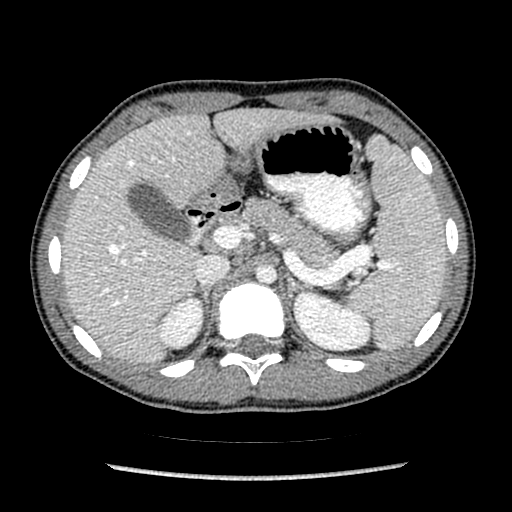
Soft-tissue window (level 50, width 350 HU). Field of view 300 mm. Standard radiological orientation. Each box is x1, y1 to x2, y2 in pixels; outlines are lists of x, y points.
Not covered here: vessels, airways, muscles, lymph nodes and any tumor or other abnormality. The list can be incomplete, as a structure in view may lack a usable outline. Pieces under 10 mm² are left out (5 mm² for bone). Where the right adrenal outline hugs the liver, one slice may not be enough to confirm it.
Axial CT image, male, 12 years old, IV and oral contrast given.
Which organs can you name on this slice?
Liver, gallbladder, right kidney, duodenum, stomach, right adrenal gland, spinal canal, pancreas, left adrenal gland, left kidney and spleen.
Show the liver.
Outline [250, 108, 327, 114, 342, 121, 270, 131, 240, 151, 225, 143, 225, 172, 183, 209, 151, 181, 144, 178, 132, 180, 124, 191, 125, 202, 144, 226, 165, 240, 197, 248, 201, 255, 193, 264, 194, 289, 171, 306, 161, 319, 159, 334, 167, 347, 166, 356, 158, 361, 133, 363, 105, 355, 74, 317, 63, 278, 64, 227, 70, 206, 82, 184, 111, 144, 149, 122, 169, 116, 207, 114, 213, 129, 216, 114].
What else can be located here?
Gallbladder: outline [137, 180, 144, 180, 152, 184, 184, 214, 188, 221, 188, 229, 186, 238, 183, 241, 173, 241, 152, 231, 130, 206, 126, 199, 126, 190, 131, 183]
Right kidney: x1=161 y1=296 x2=203 y2=348
Duodenum: outline [238, 197, 241, 199, 242, 205, 239, 215, 234, 221, 226, 223, 219, 223, 215, 221, 205, 231, 197, 246, 189, 244, 187, 242, 190, 229, 190, 220, 186, 214, 187, 208, 213, 206]
Stomach: outline [318, 125, 340, 125, 353, 133, 362, 146, 364, 160, 360, 165, 367, 172, 372, 214, 364, 234, 352, 246, 341, 248, 294, 214, 285, 197, 273, 194, 264, 185, 255, 166, 245, 175, 233, 174, 239, 187, 235, 196, 219, 203, 192, 205, 226, 175, 228, 157, 232, 152, 244, 152, 272, 132]
Right adrenal gland: x1=204 y1=291 x2=208 y2=310
Spinal canal: x1=239 y1=333 x2=268 y2=357
Pancreas: outline [252, 195, 261, 196, 283, 207, 336, 246, 340, 253, 335, 261, 322, 267, 310, 267, 281, 232, 261, 231, 250, 225, 244, 219, 242, 212, 245, 201]
Left adrenal gland: x1=286 y1=276 x2=312 y2=297
Left kidney: outline [305, 291, 328, 296, 363, 315, 370, 326, 368, 343, 354, 349, 333, 351, 320, 347, 311, 341, 299, 327, 294, 315, 294, 302, 298, 295]
Spleen: outline [374, 133, 383, 134, 391, 144, 397, 144, 426, 177, 436, 199, 444, 231, 445, 265, 437, 308, 409, 345, 391, 350, 382, 349, 374, 343, 372, 324, 366, 314, 339, 299, 358, 287, 378, 267, 379, 257, 372, 249, 371, 239, 377, 231, 380, 204, 371, 188, 373, 162, 366, 158, 364, 152]
Bones: x1=48 y1=236 x2=61 y2=273; outline [86, 157, 89, 158, 89, 167, 87, 173, 81, 183, 78, 186, 72, 188, 70, 186, 71, 175, 78, 164]; outline [74, 326, 79, 326, 95, 342, 101, 354, 99, 357, 90, 353, 79, 342, 73, 330]; x1=160 y1=360 x2=193 y2=377; outline [246, 283, 256, 288, 269, 289, 277, 296, 283, 314, 283, 330, 280, 335, 264, 336, 260, 333, 250, 332, 238, 338, 229, 339, 221, 334, 219, 304, 225, 294, 232, 288]; outline [229, 353, 237, 353, 252, 360, 255, 360, 266, 354, 272, 353, 277, 353, 282, 358, 278, 362, 266, 366, 261, 371, 258, 380, 253, 384, 248, 373, 240, 365, 228, 364, 223, 366, 220, 363, 220, 361]; x1=327 y1=358 x2=364 y2=372; outline [414, 147, 419, 148, 429, 160, 431, 164, 430, 173, 424, 173, 412, 159, 411, 152]; outline [438, 312, 441, 315, 437, 327, 423, 343, 417, 346, 415, 344, 415, 339, 421, 329, 427, 321]; x1=445 y1=219 x2=458 y2=253
Skin surface: outline [328, 77, 363, 83, 392, 101, 439, 149, 461, 189, 473, 228, 475, 273, 469, 309, 444, 354, 418, 378, 367, 401, 338, 409, 288, 413, 186, 413, 152, 407, 73, 368, 59, 354, 42, 325, 30, 276, 30, 247, 38, 212, 56, 170, 69, 152, 119, 103, 155, 84, 205, 78, 291, 80]